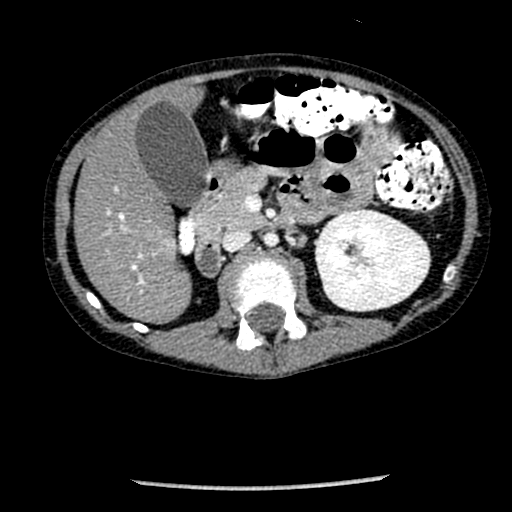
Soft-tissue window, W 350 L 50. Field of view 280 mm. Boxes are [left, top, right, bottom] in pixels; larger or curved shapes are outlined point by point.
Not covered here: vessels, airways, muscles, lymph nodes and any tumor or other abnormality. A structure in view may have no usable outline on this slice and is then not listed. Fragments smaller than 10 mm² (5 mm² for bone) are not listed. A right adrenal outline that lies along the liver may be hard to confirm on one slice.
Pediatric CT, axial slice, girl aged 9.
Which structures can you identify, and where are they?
[{"structure": "liver", "location": ["outline 180,86 205,88 192,114 176,99 159,95 139,109 131,132 132,148 139,167 172,210 177,255 190,280 189,301 180,315 169,321 147,322 114,307 88,277 76,247 74,206 85,157 99,131 137,100"], "area": "50.2 cm²"},
{"structure": "gallbladder", "location": ["outline 160,97 174,100 185,110 205,148 207,186 202,198 193,206 179,206 165,198 149,180 136,155 133,137 136,118 147,103"], "area": "18.1 cm²"},
{"structure": "large intestine", "location": ["outline 181,216 186,216 189,219 193,230 194,248 188,255 183,255 180,252 178,244 177,227", "outline 282,73 329,78 363,94 384,96 394,106 394,115 385,123 366,119 345,130 335,129 313,135 291,125 275,124 271,119 275,110 273,102 255,119 242,117 219,102 222,93 235,91 254,76", "outline 417,135 426,135 436,144 453,179 451,191 444,195 436,207 428,211 387,205 380,198 375,184 378,167 387,161 403,142"], "area": "35.7 cm²"},
{"structure": "duodenum", "location": ["outline 210,174 222,182 217,195 220,217 219,239 221,263 218,271 213,276 208,277 200,271 195,261 197,240 189,212 204,199 208,190", "[277, 214, 289, 226]"], "area": "7.0 cm²"},
{"structure": "stomach", "location": ["outline 225,157 238,158 241,161 242,166 226,179 223,179 216,176 213,173 211,169 211,163 216,159"], "area": "1.6 cm²"},
{"structure": "pancreas", "location": ["outline 250,165 265,173 267,182 260,190 247,193 243,198 243,206 249,212 262,213 267,222 252,230 224,230 222,228 219,205 220,192 228,179 241,169"], "area": "6.6 cm²"},
{"structure": "spinal canal", "location": ["outline 260,304 272,304 281,309 283,312 283,322 279,327 272,331 261,331 254,329 249,324 249,311"]},
{"structure": "small intestine", "location": ["outline 364,122 393,128 401,135 392,154 375,167 371,201 361,207 332,213 315,223 297,223 278,201 276,191 284,178 271,175 255,164 250,157 252,146 262,134 274,128 294,129 314,137 341,132 357,144 362,134 360,125"], "area": "29.1 cm²"},
{"structure": "left kidney", "location": ["outline 358,210 378,212 402,223 424,241 429,251 427,272 410,294 393,304 363,311 344,309 330,300 324,291 316,262 316,246 326,225 342,214"], "area": "26.9 cm²"},
{"structure": "bones", "location": ["[87, 292, 99, 307]", "[134, 323, 147, 331]", "outline 242,318 246,321 248,326 254,333 254,338 260,339 261,342 259,345 256,345 251,349 242,349 237,345 237,339 240,332 240,322", "outline 262,261 274,262 287,272 295,293 293,300 294,313 305,327 305,333 301,337 290,337 290,332 283,326 286,312 280,305 272,301 264,299 250,307 242,316 240,313 238,308 242,304 243,297 238,291 240,289 238,285 239,280 250,264 253,265", "[445, 267, 456, 281]"]},
{"structure": "skin surface", "location": ["outline 265,52 309,54 356,64 383,74 419,94 462,132 481,166 491,209 488,252 475,286 451,317 416,339 356,359 275,379 247,379 187,371 133,358 101,345 68,314 46,271 42,247 44,192 58,152 91,114 156,73 201,60"]}]